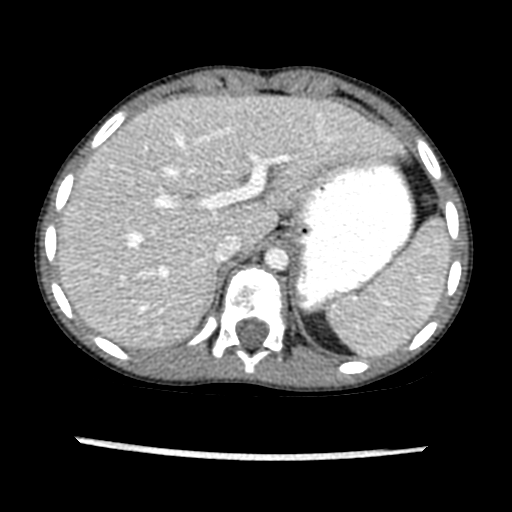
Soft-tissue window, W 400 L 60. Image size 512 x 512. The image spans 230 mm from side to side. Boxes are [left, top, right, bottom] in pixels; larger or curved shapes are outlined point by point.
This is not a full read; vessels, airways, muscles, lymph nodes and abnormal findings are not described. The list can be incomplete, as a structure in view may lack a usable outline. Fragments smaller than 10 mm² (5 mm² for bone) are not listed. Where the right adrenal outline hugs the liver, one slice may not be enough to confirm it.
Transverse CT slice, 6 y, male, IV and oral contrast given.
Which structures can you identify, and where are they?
| Label | Position |
|---|---|
| Vertebral canal | outline 247,318 255,318 262,321 267,326 267,334 265,338 257,345 246,345 237,336 236,325 241,320 |
| Liver | outline 190,96 328,100 355,110 391,134 409,156 372,155 340,163 318,173 302,188 291,208 279,217 267,236 212,272 201,315 189,336 161,347 133,347 91,327 71,304 59,271 60,231 78,180 96,153 144,112 169,100 |
| Spleen | outline 433,217 443,220 449,239 447,274 435,308 425,323 393,351 376,357 357,355 329,324 327,309 335,301 358,293 373,281 403,252 422,224 |
| Stomach | outline 380,157 394,162 410,187 415,205 411,234 392,260 368,281 349,293 335,297 318,311 304,312 295,297 297,251 289,233 296,207 306,188 323,174 346,164 |
| Large bowel | [421, 191, 432, 211] |
| Right adrenal | outline 213,278 216,279 211,305 203,315 203,310 211,290 |
| Bone | [45, 226, 56, 260]; [52, 283, 72, 317]; [56, 174, 73, 210]; [92, 112, 124, 147]; [94, 337, 127, 359]; [190, 317, 216, 344]; outline 253,267 271,274 279,286 281,303 279,314 284,327 281,347 276,351 265,346 263,343 269,333 269,325 256,316 250,316 236,322 235,334 239,343 225,347 221,355 217,357 213,349 220,335 221,317 225,309 230,282 238,272; [237, 351, 267, 372]; [339, 361, 367, 374]; [409, 322, 436, 349]; [418, 140, 440, 179]; [445, 201, 458, 238]; [447, 261, 461, 295] |
| Body surface (skin) | outline 218,64 258,68 305,65 352,76 375,86 400,103 438,148 459,185 469,215 472,268 465,297 452,323 436,344 414,363 362,387 318,394 243,384 159,385 126,377 99,363 73,343 53,319 36,277 34,240 42,204 62,163 83,136 134,90 174,72 |